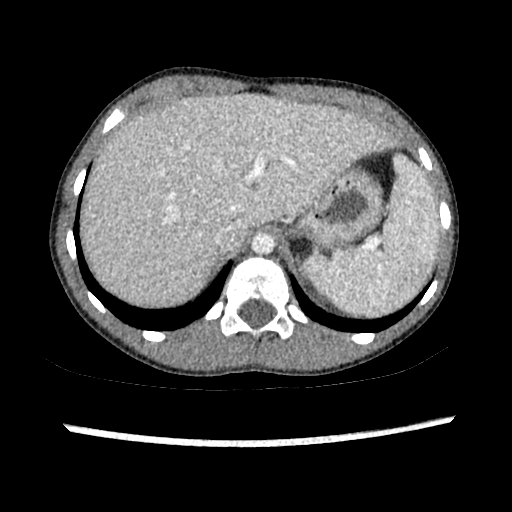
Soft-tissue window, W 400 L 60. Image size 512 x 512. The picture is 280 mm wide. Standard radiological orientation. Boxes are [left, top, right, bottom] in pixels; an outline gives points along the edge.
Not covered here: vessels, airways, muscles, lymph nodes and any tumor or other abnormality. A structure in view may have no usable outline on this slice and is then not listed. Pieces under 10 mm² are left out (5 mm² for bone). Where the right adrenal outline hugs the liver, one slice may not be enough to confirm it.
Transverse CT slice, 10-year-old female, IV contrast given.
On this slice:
- Spinal canal: [237, 299, 277, 329]
- Right lung: outline 78,248 91,277 106,294 134,310 140,310 147,314 167,314 188,307 211,286 218,275 226,268 227,273 217,298 202,315 174,329 143,329 121,319 88,288 80,270
- Left lung: outline 295,282 301,289 301,291 317,308 336,318 342,318 344,320 350,320 353,322 373,322 375,320 381,320 383,318 387,318 389,316 397,314 408,306 410,306 410,308 394,323 378,331 345,331 343,329 337,329 325,323 321,323 307,315 294,291 293,284
- Liver: outline 236,92 335,106 384,126 401,143 365,154 350,163 301,213 255,225 242,242 217,258 204,285 186,301 169,307 151,308 114,295 92,272 80,239 86,183 102,142 121,123 162,104 183,98
- Spleen: outline 395,152 417,165 431,186 438,213 437,252 427,280 411,299 389,313 361,317 340,309 318,291 304,270 304,260 312,254 330,256 351,248 375,249 381,244 395,182
- Stomach: outline 353,165 365,170 378,182 383,195 381,217 370,232 357,239 336,245 322,245 308,236 298,226 298,222 329,185
- Left adrenal gland: [295, 256, 305, 278]
- Bones: [66, 231, 75, 258]; [73, 170, 85, 195]; [88, 292, 105, 312]; [103, 109, 124, 132]; [143, 331, 164, 342]; [206, 302, 223, 319]; outline 257,257 270,260 277,265 287,284 289,296 284,309 293,324 293,329 291,334 285,338 276,331 259,331 277,314 275,306 262,296 257,298 250,296 236,310 237,315 255,333 248,330 225,335 222,332 221,320 228,302 225,294 227,285 238,265 245,260; [288, 305, 307, 323]; [351, 333, 374, 344]; [419, 148, 432, 170]; [420, 281, 437, 304]; [439, 202, 450, 228]
- Skin surface: outline 182,66 252,76 303,76 359,84 389,98 420,127 447,169 458,216 457,252 451,277 441,300 423,323 377,357 335,373 300,376 250,371 190,377 161,371 131,357 83,319 62,286 50,252 50,223 60,178 90,125 114,98 155,72